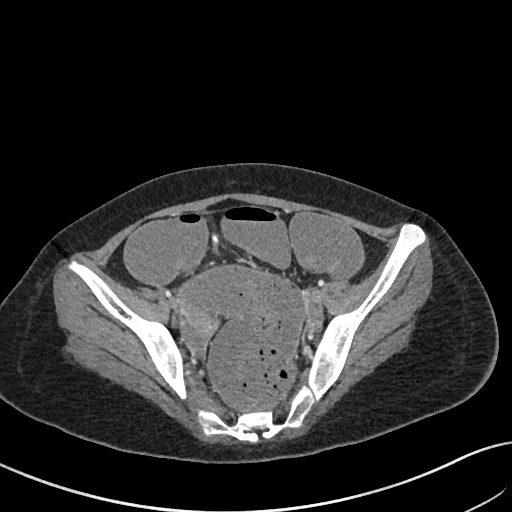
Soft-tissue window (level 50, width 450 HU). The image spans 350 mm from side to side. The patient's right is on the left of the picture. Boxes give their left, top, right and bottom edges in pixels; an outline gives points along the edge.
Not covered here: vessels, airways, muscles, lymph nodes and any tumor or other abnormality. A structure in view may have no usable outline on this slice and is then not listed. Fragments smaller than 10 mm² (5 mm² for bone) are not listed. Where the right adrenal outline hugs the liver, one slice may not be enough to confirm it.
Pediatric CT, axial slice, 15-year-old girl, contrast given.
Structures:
Large intestine at outline (185, 213) (198, 213) (207, 222) (208, 244) (199, 265) (177, 276) (164, 287) (133, 277) (122, 258) (122, 251) (131, 232) (151, 220) (164, 220); outline (227, 264) (277, 275) (295, 284) (303, 294) (304, 318) (293, 355) (297, 371) (293, 384) (289, 389) (284, 386) (265, 389) (241, 412) (216, 395) (208, 377) (210, 343) (223, 320) (189, 303) (180, 302) (176, 297) (178, 287) (189, 278); outline (235, 207) (255, 207) (272, 212) (280, 217) (286, 228) (292, 217) (303, 211) (340, 220) (359, 236) (364, 251) (363, 264) (347, 279) (320, 273) (307, 274) (292, 251) (290, 265) (279, 269) (222, 235) (222, 216); 112.0 cm². Uterus and cervix at outline (180, 304) (191, 306) (205, 314) (216, 318) (219, 321) (219, 323) (214, 331) (209, 336) (207, 336) (196, 329) (182, 312); 3.1 cm². The gonads (ovaries) are at outline (182, 318) (185, 318) (199, 333) (209, 339) (206, 345) (205, 354) (202, 358) (196, 356) (186, 344) (181, 332) (180, 321); left=306, top=288, right=323, bottom=331; 5.2 cm². Small intestine: left=210, top=222, right=220, bottom=248. Rectum at outline (273, 388) (282, 388) (288, 391) (284, 399) (277, 406) (272, 409) (263, 411) (246, 411) (250, 404) (261, 394); 2.9 cm². Bones at outline (73, 262) (91, 270) (135, 314) (145, 320) (160, 323) (166, 328) (181, 356) (186, 394) (184, 398) (179, 396) (159, 372) (139, 336) (110, 313) (84, 280) (70, 267); outline (304, 386) (311, 392) (313, 401) (304, 414) (300, 424) (294, 427) (287, 425) (268, 438) (263, 435) (264, 432) (269, 430) (265, 424) (260, 426) (253, 425) (243, 430) (245, 434) (254, 433) (257, 436) (255, 441) (250, 441) (241, 440) (227, 433) (207, 434) (198, 421) (201, 411) (210, 412) (215, 414) (224, 424) (234, 427) (238, 423) (239, 417) (244, 414) (270, 412) (271, 423) (274, 426) (282, 425) (288, 419) (294, 398); outline (410, 224) (421, 229) (424, 240) (408, 254) (391, 285) (359, 323) (339, 375) (316, 399) (309, 384) (309, 374) (316, 350) (329, 323) (336, 316) (352, 312) (363, 303) (377, 283) (403, 226). The skin surface is at outline (248, 162) (293, 166) (333, 176) (382, 194) (436, 221) (475, 272) (495, 315) (499, 338) (497, 357) (483, 385) (450, 409) (377, 437) (312, 455) (260, 463) (196, 463) (119, 451) (71, 435) (1, 401) (1, 299) (57, 233) (113, 198) (154, 178) (191, 168).